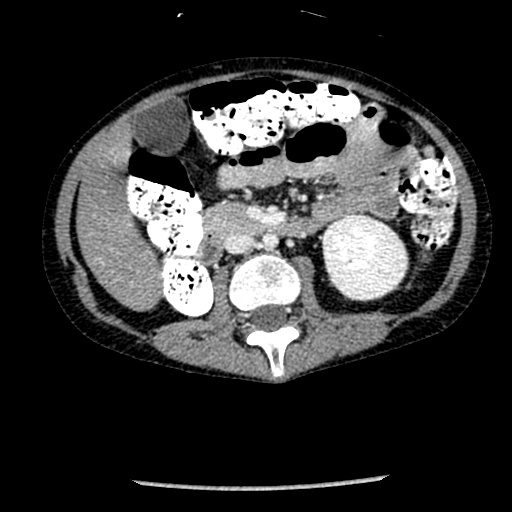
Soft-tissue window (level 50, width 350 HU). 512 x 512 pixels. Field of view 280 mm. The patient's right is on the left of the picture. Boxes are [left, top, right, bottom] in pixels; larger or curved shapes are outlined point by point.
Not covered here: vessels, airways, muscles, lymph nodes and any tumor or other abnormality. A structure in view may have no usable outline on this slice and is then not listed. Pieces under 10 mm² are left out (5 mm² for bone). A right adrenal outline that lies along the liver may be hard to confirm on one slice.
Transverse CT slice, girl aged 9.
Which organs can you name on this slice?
Spinal canal, liver, gallbladder, pancreas, duodenum, small intestine, large intestine and left kidney.
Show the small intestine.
Outline 369,102 384,107 390,120 400,123 412,133 420,154 414,164 399,170 396,187 399,209 393,218 382,219 367,211 348,213 320,228 311,215 312,204 344,189 330,175 286,177 277,185 263,188 245,185 220,190 217,187 219,166 244,149 271,144 280,146 296,130 310,124 351,121.
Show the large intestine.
Outline 137,149 154,156 178,158 201,201 201,238 194,256 209,276 212,302 199,315 185,314 167,300 162,265 165,255 150,239 146,221 130,210 127,167 131,154; outline 258,75 338,84 357,97 359,112 349,120 315,121 288,127 278,140 262,145 245,145 234,155 218,153 198,131 190,112 188,93 208,82; outline 428,145 442,153 453,170 456,204 453,225 447,239 433,251 428,261 424,261 418,257 418,247 410,230 410,224 415,216 402,207 398,192 405,172 424,157 423,149.
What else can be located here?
- Spinal canal: [252, 306, 285, 330]
- Liver: outline 128,118 131,119 131,141 124,172 125,200 162,274 159,300 147,310 128,307 101,284 84,258 77,234 78,195 86,165 102,140
- Gallbladder: outline 170,96 179,98 185,105 189,120 188,134 182,146 174,154 160,155 147,150 137,141 133,130 134,117 144,106
- Pancreas: [205, 203, 268, 239]
- Duodenum: [196, 224, 223, 265]; [272, 217, 316, 237]
- Left kidney: outline 349,215 366,216 385,224 400,238 407,252 408,262 403,277 391,290 378,297 363,300 347,297 335,287 326,271 322,241 324,232 333,222
- Bones: outline 261,254 276,256 293,269 299,282 298,293 293,300 286,303 268,302 250,309 240,309 230,298 232,279 241,266; outline 288,326 291,326 296,329 298,331 298,335 285,347 282,361 282,373 280,375 274,375 270,359 266,351 260,345 249,344 246,340 252,332 260,330 264,332 273,332
- Skin surface: outline 259,56 320,60 375,76 429,109 465,145 479,169 489,199 491,250 477,293 447,328 409,345 291,381 260,383 189,373 123,355 92,341 67,318 50,288 42,259 42,220 46,197 65,154 95,122 144,86 193,66